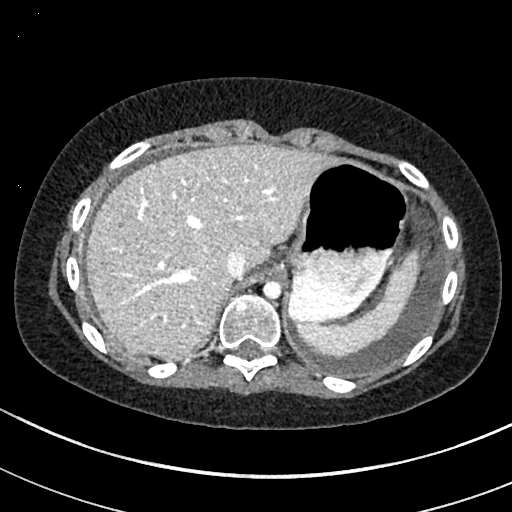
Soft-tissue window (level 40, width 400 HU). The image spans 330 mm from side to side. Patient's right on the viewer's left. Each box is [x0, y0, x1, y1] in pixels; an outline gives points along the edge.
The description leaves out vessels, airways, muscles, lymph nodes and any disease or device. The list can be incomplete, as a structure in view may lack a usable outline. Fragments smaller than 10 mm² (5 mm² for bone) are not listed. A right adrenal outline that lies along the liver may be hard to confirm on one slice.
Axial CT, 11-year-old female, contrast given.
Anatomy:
| Structure | Location |
|---|---|
| Spinal canal | [240, 340, 259, 358] |
| Liver | outline 238,145 312,152 338,158 341,162 328,165 316,174 305,191 293,231 285,241 274,245 260,264 247,268 240,255 227,260 226,270 233,280 223,296 209,337 200,349 173,360 143,355 112,333 94,302 87,273 87,249 96,216 113,189 141,168 195,150; about 135.3 cm² on this slice |
| Spleen | outline 414,249 417,249 419,256 415,285 395,323 379,341 338,358 321,355 304,343 297,331 299,324 344,325 375,307 384,295 392,270; about 18.4 cm² on this slice |
| Stomach | outline 344,163 360,166 399,186 407,199 407,217 381,282 362,305 332,322 293,321 287,312 291,277 287,252 298,231 311,184 326,168; about 59.0 cm² on this slice |
| Skeleton | [66, 258, 79, 290]; [72, 198, 90, 230]; outline 84,323 87,323 92,326 101,336 105,348 104,352 95,347 86,337 82,328; outline 137,143 145,143 149,145 131,161 118,167 113,168 110,166 112,162 123,151; [148, 362, 176, 378]; [220, 296, 279, 348]; outline 227,355 232,355 249,362 266,355 272,355 276,359 276,362 273,365 261,367 248,380 239,369 224,363 223,360; [323, 377, 354, 392]; outline 402,163 409,164 420,172 426,180 427,186 423,187 411,181 400,169 400,164; outline 427,337 431,338 431,343 429,347 416,360 405,365 404,363 413,348 420,341; [442, 217, 458, 248]; [442, 272, 457, 303] |
| Outer skin contour | outline 230,76 298,80 373,96 425,123 468,166 487,200 497,232 501,301 487,352 477,368 459,385 418,407 358,426 287,431 225,429 170,421 117,405 62,379 28,351 14,312 16,260 36,194 59,153 89,121 129,96 174,82 |